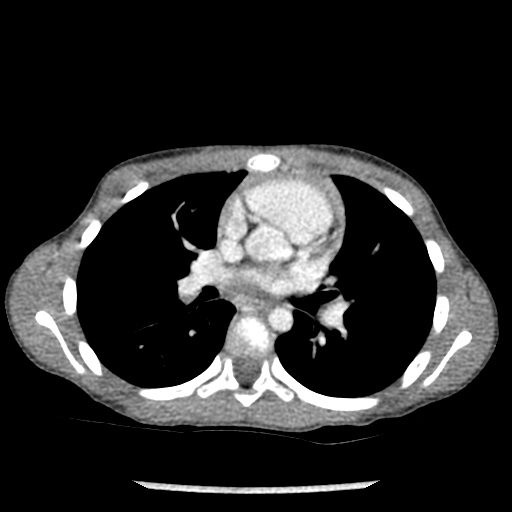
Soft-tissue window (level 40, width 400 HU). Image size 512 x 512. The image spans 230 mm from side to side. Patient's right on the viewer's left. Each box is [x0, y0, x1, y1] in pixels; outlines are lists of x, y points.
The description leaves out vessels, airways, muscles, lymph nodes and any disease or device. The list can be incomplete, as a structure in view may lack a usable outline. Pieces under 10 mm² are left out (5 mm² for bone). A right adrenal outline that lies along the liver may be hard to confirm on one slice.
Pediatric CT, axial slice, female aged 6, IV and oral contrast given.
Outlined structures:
Spinal canal: outline 248,357 253,358 258,362 260,366 260,371 258,377 254,381 251,383 242,383 235,376 234,366 238,360
Right lung: outline 222,172 244,174 221,204 212,246 200,247 183,234 178,213 186,204 184,199 169,218 182,247 194,254 187,263 187,272 175,280 175,300 181,304 178,309 194,302 207,286 214,288 217,294 204,302 228,302 235,309 227,322 223,342 209,364 190,379 160,387 137,385 108,367 86,336 78,314 78,273 82,259 104,225 145,192 184,176 with a hole 153,321 158,324 124,340 131,331; 45.4 cm²
Left lung: outline 336,176 346,176 366,184 408,218 425,247 435,278 431,324 420,347 397,377 364,395 327,395 307,387 287,371 276,350 276,341 294,326 296,311 311,319 312,332 317,328 315,334 307,339 311,344 312,360 316,358 318,349 326,345 330,333 344,342 348,339 344,314 356,298 344,296 337,285 340,277 330,271 330,265 344,243 347,225 346,202 334,180; [295, 292, 334, 313]; 39.0 cm²
Heart: outline 274,181 299,181 313,186 328,200 334,215 334,239 324,268 300,288 286,293 265,291 238,276 225,261 220,246 221,216 230,197 250,186; 21.2 cm²
Esophagus: [231, 292, 267, 312]
Bones: outline 39,311 45,311 51,316 69,352 83,368 84,370 81,373 78,372 72,365 54,333 48,327 41,325 36,321 35,315; [63, 279, 76, 314]; [78, 220, 100, 246]; [79, 342, 100, 374]; [122, 182, 147, 201]; outline 217,356 219,357 221,363 218,372 202,382 190,394 186,396 175,397 167,400 155,400 145,396 142,393 144,390 172,387 188,382 204,372 211,365; outline 227,359 231,362 232,374 238,384 237,387 234,389 221,388 217,389 205,397 200,396 198,394 198,389 212,382 221,375; outline 265,362 268,365 270,377 278,385 292,392 293,396 289,401 284,401 272,389 265,388 257,398 248,406 245,406 236,398 236,395 253,395 258,392 253,386 260,376; [241, 319, 267, 347]; [248, 154, 279, 171]; outline 276,357 283,369 292,378 305,388 317,394 333,398 370,398 375,402 370,407 358,410 334,410 323,408 306,402 301,399 293,389 274,375 272,372 272,363 274,358; [384, 189, 412, 213]; [403, 353, 429, 386]; outline 463,331 469,332 471,334 471,339 465,345 458,348 449,357 433,381 425,385 425,379 435,371 449,351 455,339; [427, 241, 444, 271]; [434, 297, 448, 331]
Skin surface: outline 290,143 333,144 372,154 403,170 427,193 449,232 484,280 497,313 497,334 491,353 478,374 463,388 408,414 359,426 297,433 152,427 102,405 70,382 42,369 25,354 16,340 4,307 6,285 30,252 80,213 98,183 112,168 142,154 177,147